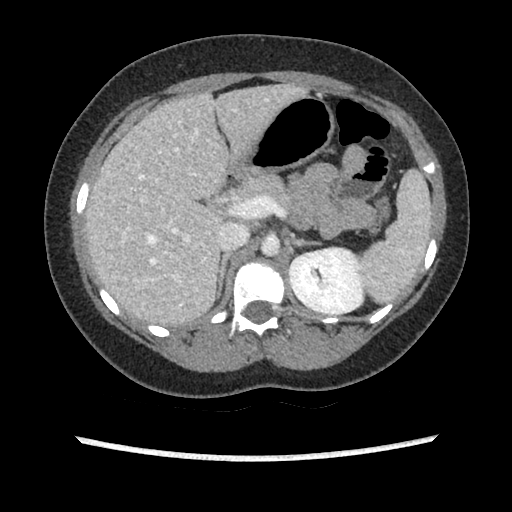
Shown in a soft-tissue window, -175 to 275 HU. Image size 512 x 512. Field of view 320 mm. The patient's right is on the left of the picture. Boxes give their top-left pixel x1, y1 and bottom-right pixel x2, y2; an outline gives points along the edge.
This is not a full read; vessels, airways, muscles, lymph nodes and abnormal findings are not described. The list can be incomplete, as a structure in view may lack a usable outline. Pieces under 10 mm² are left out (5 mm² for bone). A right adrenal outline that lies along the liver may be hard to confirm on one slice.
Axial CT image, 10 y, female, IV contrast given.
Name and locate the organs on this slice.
| Structure | Location |
|---|---|
| Spinal canal | x1=240 y1=300 x2=274 y2=324 |
| Liver | outline [267, 84, 294, 84, 309, 90, 272, 115, 242, 161, 206, 201, 208, 207, 223, 220, 215, 235, 220, 252, 211, 306, 196, 320, 182, 325, 159, 325, 135, 318, 106, 291, 90, 261, 85, 209, 98, 170, 114, 146, 154, 108, 192, 94, 208, 93, 215, 98, 225, 92]; 113.2 cm² |
| Spleen | outline [410, 168, 422, 174, 429, 191, 429, 239, 421, 262, 408, 284, 391, 301, 379, 303, 366, 293, 359, 272, 359, 256, 374, 243, 386, 238, 386, 228, 398, 217, 396, 196, 400, 182]; 21.6 cm² |
| Stomach | outline [305, 96, 323, 100, 333, 114, 333, 133, 323, 150, 290, 169, 237, 176, 234, 172, 273, 116, 286, 104]; 18.7 cm² |
| Pancreas | outline [273, 174, 278, 175, 282, 181, 288, 199, 287, 206, 285, 206, 275, 197, 266, 193, 256, 195, 235, 204, 233, 203, 235, 195, 249, 179]; 4.0 cm² |
| Duodenum | outline [231, 173, 239, 179, 246, 178, 246, 180, 238, 188, 230, 200, 222, 203, 214, 203, 212, 198, 223, 187, 229, 174]; 1.9 cm² |
| Small intestine | outline [352, 145, 382, 146, 390, 159, 387, 177, 372, 198, 375, 213, 368, 229, 349, 230, 332, 239, 325, 239, 314, 230, 294, 230, 290, 225, 290, 201, 285, 180, 319, 161, 338, 166, 342, 152]; 27.0 cm² |
| Large intestine | x1=333 y1=97 x2=391 y2=146; x1=370 y1=194 x2=392 y2=235; 10.4 cm² |
| Right adrenal gland | x1=216 y1=254 x2=228 y2=299 |
| Left adrenal gland | x1=291 y1=238 x2=310 y2=246 |
| Left kidney | outline [328, 246, 347, 248, 357, 256, 364, 299, 357, 308, 344, 314, 324, 313, 308, 308, 297, 298, 288, 278, 289, 265, 295, 257]; 16.4 cm² |
| Bones | x1=76 y1=183 x2=88 y2=212; x1=100 y1=290 x2=119 y2=314; x1=148 y1=325 x2=168 y2=336; x1=211 y1=312 x2=225 y2=323; outline [250, 263, 258, 263, 270, 267, 278, 273, 284, 287, 282, 298, 278, 303, 255, 299, 249, 301, 240, 311, 239, 313, 242, 316, 258, 325, 273, 317, 276, 318, 277, 327, 266, 328, 260, 334, 252, 329, 240, 330, 237, 322, 232, 331, 235, 279, 241, 267]; x1=323 y1=317 x2=337 y2=322; x1=370 y1=304 x2=391 y2=322; x1=423 y1=162 x2=434 y2=172; x1=424 y1=240 x2=436 y2=268 |
| Skin surface | outline [226, 34, 313, 38, 349, 46, 374, 56, 398, 72, 430, 104, 459, 149, 467, 179, 469, 237, 457, 282, 437, 315, 414, 343, 387, 367, 361, 381, 323, 391, 263, 387, 205, 398, 160, 393, 123, 374, 94, 348, 66, 311, 54, 285, 46, 255, 44, 204, 54, 160, 76, 119, 117, 73, 139, 58, 181, 42] |